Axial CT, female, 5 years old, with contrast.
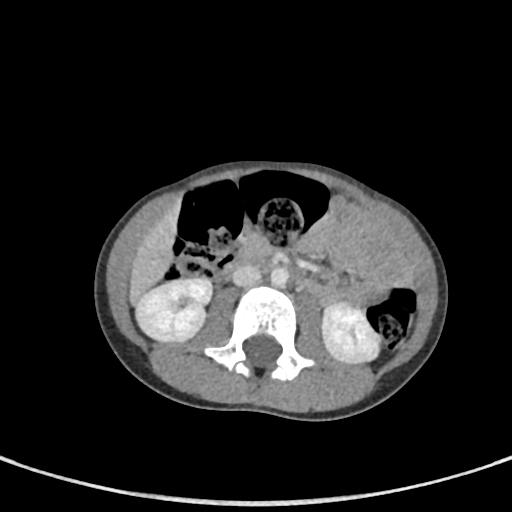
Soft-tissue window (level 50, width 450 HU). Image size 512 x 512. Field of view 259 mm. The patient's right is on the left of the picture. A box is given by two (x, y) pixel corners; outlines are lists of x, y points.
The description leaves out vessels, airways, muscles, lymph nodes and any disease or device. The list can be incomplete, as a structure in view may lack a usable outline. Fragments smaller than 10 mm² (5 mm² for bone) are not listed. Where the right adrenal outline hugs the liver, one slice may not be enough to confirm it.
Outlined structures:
- Spinal canal: (245, 334)-(279, 365)
- Liver: outline (179, 198) (180, 202) (175, 219) (171, 250) (165, 271) (132, 306) (129, 302) (129, 281) (134, 255) (150, 229); 6.4 cm²
- Duodenum: outline (247, 257) (264, 258) (275, 264) (292, 266) (298, 270) (299, 278) (297, 282) (291, 286) (288, 284) (288, 272) (283, 267) (273, 269) (268, 274) (263, 274) (257, 267) (247, 265) (237, 268) (231, 274) (229, 280) (226, 283) (222, 279) (222, 276) (229, 264) (240, 258); 2.2 cm²
- Small intestine: (240, 232)-(273, 257); outline (334, 194) (366, 208) (388, 227) (409, 257) (417, 285) (393, 283) (385, 296) (360, 308) (346, 301) (320, 305) (314, 295) (296, 285) (302, 270) (319, 272) (324, 266) (322, 258) (292, 251) (330, 211); 23.5 cm²
- Large intestine: outline (266, 168) (288, 170) (327, 184) (331, 198) (326, 214) (290, 249) (277, 249) (257, 231) (250, 231) (243, 238) (237, 257) (224, 267) (215, 283) (205, 276) (162, 281) (170, 264) (183, 193) (208, 182); (362, 286)-(419, 351); 36.0 cm²
- Right kidney: outline (183, 278) (205, 278) (212, 285) (211, 299) (203, 308) (206, 317) (202, 326) (191, 338) (182, 342) (164, 342) (146, 335) (135, 317) (138, 302) (151, 289); 9.9 cm²
- Left kidney: outline (339, 302) (354, 306) (367, 320) (381, 346) (381, 351) (376, 358) (360, 363) (345, 363) (334, 358) (326, 349) (322, 337) (323, 309) (328, 304); 7.2 cm²
- Bones: outline (258, 287) (277, 290) (286, 296) (293, 306) (295, 313) (293, 344) (295, 350) (312, 363) (303, 367) (291, 379) (279, 379) (272, 374) (277, 367) (282, 346) (268, 332) (265, 325) (261, 325) (242, 342) (244, 353) (242, 363) (247, 369) (245, 374) (229, 368) (206, 353) (208, 348) (222, 347) (229, 341) (233, 332) (234, 316) (242, 297) (251, 289)
- Skin surface: outline (242, 161) (314, 164) (348, 174) (406, 207) (434, 241) (447, 279) (447, 307) (441, 333) (418, 371) (379, 404) (355, 415) (324, 421) (193, 407) (165, 397) (145, 385) (121, 363) (110, 347) (96, 312) (94, 279) (100, 251) (112, 228) (133, 204) (153, 190) (212, 166)